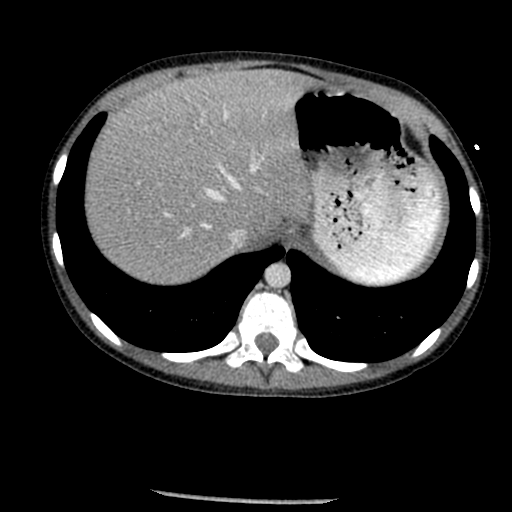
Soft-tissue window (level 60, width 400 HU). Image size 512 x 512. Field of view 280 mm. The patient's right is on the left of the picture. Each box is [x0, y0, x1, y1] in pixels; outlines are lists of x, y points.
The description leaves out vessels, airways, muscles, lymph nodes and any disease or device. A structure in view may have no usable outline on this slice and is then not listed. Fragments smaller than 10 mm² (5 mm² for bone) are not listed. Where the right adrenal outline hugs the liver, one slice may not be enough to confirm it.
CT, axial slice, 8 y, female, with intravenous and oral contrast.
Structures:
Right lung: outline 102,113 105,118 87,154 82,205 89,237 109,264 141,284 177,288 198,282 235,256 271,248 283,250 278,259 264,267 243,299 231,328 210,347 196,351 160,351 128,341 86,304 68,274 56,223 58,187 73,145 90,121; area 45.6 cm²
Liver: outline 248,69 292,72 333,86 310,90 294,105 299,152 306,171 306,203 298,225 284,239 238,251 189,281 162,284 132,276 101,251 86,218 90,155 108,116 122,104 166,84 194,76; area 114.0 cm²
Vertebral canal: outline 261,334 270,334 275,337 278,341 277,345 268,353 263,353 255,343 256,337
Left lung: outline 433,137 453,155 463,171 474,220 473,257 455,306 419,342 388,359 347,361 321,355 310,346 300,328 292,299 292,270 287,254 294,250 329,275 371,290 392,288 423,276 444,247 452,209 446,176 430,146; area 44.8 cm²
Stomach: outline 313,92 340,92 356,96 396,116 401,123 401,143 428,162 439,179 442,216 436,239 421,265 398,282 381,286 358,283 340,272 312,239 315,201 302,151 296,106; area 61.9 cm²
Bone: [53, 234, 62, 263]; [54, 155, 66, 183]; outline 92,314 95,315 116,336 119,341 119,344 116,344 107,338 95,326 91,317; outline 231,332 235,334 238,343 229,351 212,355 205,355 189,362 176,362 168,359 163,355 165,353 191,353 207,350 219,344; outline 263,293 275,294 282,298 291,311 291,319 296,333 289,354 293,354 302,365 297,371 288,370 280,361 268,362 268,357 280,344 278,338 271,331 262,331 254,338 254,343 262,355 260,362 249,359 241,365 233,367 226,361 242,346 239,325 246,306 255,295; outline 303,338 309,348 319,356 338,362 362,363 365,365 364,367 358,370 351,372 343,372 328,367 317,361 303,357 294,350 297,342; [414, 329, 439, 355]; [468, 260, 478, 286]; [470, 188, 479, 213]
Body surface (skin): outline 220,50 297,54 384,74 415,88 447,120 483,190 488,215 489,255 483,289 473,312 453,344 433,362 389,385 349,395 315,398 220,395 177,387 143,375 97,347 74,323 52,279 42,239 44,183 58,146 92,100 125,73 167,56